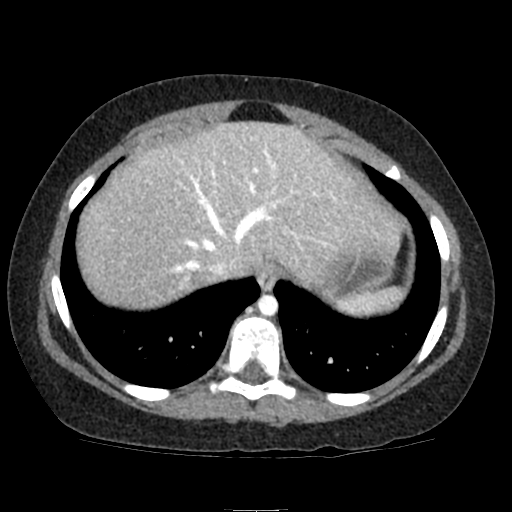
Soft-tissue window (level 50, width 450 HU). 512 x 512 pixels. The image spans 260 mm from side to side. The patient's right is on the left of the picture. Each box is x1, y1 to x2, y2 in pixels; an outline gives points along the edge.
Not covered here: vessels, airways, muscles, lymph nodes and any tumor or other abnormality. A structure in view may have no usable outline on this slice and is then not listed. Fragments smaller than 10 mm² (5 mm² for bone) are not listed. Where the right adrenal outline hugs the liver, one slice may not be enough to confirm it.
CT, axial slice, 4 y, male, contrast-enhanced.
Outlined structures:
Right lung: outline [75, 214, 73, 254, 77, 273, 89, 295, 100, 306, 113, 312, 155, 316, 201, 290, 237, 285, 250, 279, 256, 283, 259, 294, 233, 318, 223, 347, 208, 369, 182, 385, 155, 387, 134, 383, 113, 373, 92, 354, 76, 328, 61, 279, 64, 239]; about 32.2 cm² on this slice. The liver is at outline [232, 122, 280, 124, 311, 139, 394, 220, 400, 232, 397, 253, 393, 256, 384, 246, 367, 237, 354, 237, 340, 242, 329, 252, 312, 281, 295, 275, 273, 259, 264, 259, 254, 273, 203, 285, 157, 307, 126, 308, 99, 299, 88, 287, 78, 258, 79, 223, 88, 203, 107, 186, 116, 171, 132, 160]; about 101.0 cm² on this slice. Spinal canal: x1=241 y1=360 x2=264 y2=383. The esophagus is at x1=257 y1=264 x2=278 y2=290; about 1.1 cm² on this slice. Left lung: outline [368, 168, 398, 184, 415, 201, 429, 225, 439, 255, 437, 308, 419, 348, 394, 375, 360, 391, 327, 391, 307, 381, 292, 366, 284, 348, 278, 314, 280, 302, 274, 289, 278, 283, 292, 286, 312, 296, 332, 312, 359, 322, 393, 316, 408, 301, 418, 270, 416, 231, 408, 216, 378, 188]; about 34.1 cm² on this slice. Stomach at outline [353, 239, 371, 240, 379, 244, 391, 258, 391, 273, 385, 282, 372, 289, 351, 297, 333, 299, 321, 289, 317, 275, 326, 258, 341, 244]; about 8.7 cm² on this slice. Spleen at x1=334 y1=286 x2=405 y2=316; about 3.5 cm² on this slice. The skeleton is at outline [54, 276, 58, 278, 63, 292, 68, 311, 69, 326, 67, 326, 64, 323, 55, 305, 51, 288, 51, 282]; x1=69 y1=176 x2=94 y2=209; x1=125 y1=385 x2=168 y2=401; outline [251, 317, 263, 318, 275, 328, 278, 334, 279, 354, 277, 378, 295, 390, 293, 397, 287, 398, 270, 393, 250, 399, 237, 392, 217, 388, 212, 391, 210, 388, 212, 384, 219, 385, 229, 377, 254, 386, 273, 378, 255, 356, 249, 358, 237, 371, 233, 372, 225, 368, 229, 363, 232, 333, 236, 324]; x1=327 y1=393 x2=369 y2=406; x1=386 y1=166 x2=399 y2=179; outline [442, 308, 445, 308, 446, 317, 441, 333, 428, 354, 419, 361, 419, 356, 428, 333, 436, 316]; outline [432, 216, 435, 216, 440, 221, 447, 236, 449, 244, 449, 255, 446, 260, 442, 258, 434, 236, 430, 222]. Outer skin contour at outline [197, 74, 295, 78, 353, 92, 402, 116, 437, 153, 483, 236, 493, 274, 494, 308, 489, 339, 479, 369, 456, 408, 436, 426, 415, 437, 368, 451, 322, 449, 195, 453, 89, 437, 63, 422, 46, 401, 18, 349, 6, 299, 12, 248, 28, 203, 65, 142, 96, 109, 139, 86].